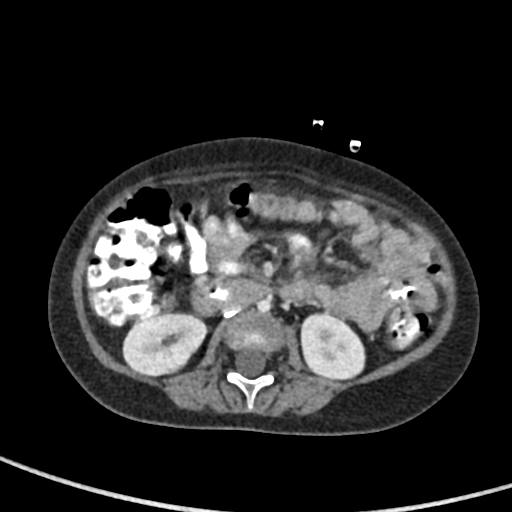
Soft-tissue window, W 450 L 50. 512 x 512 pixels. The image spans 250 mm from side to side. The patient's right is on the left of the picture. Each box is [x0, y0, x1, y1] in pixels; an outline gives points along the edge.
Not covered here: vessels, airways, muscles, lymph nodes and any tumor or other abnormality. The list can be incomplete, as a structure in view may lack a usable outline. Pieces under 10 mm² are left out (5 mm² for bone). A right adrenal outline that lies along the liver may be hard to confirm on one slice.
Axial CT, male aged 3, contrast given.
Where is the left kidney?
Outline 314,314 334,316 345,323 360,339 364,349 365,362 357,375 343,380 332,379 319,375 309,368 302,350 301,327 305,319.
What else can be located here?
- Spinal canal: outline 248,350 255,350 259,352 263,356 265,361 263,370 254,377 248,377 242,374 238,370 235,363 236,356 239,353
- Liver: [88, 290, 93, 308]
- Duodenum: outline 230,276 242,277 260,282 269,286 271,291 256,301 242,305 226,305 214,316 201,316 195,313 191,304 191,293 196,288 205,286 216,278
- Small intestine: outline 193,196 207,196 209,213 220,217 227,211 245,231 253,228 298,228 311,239 329,225 326,207 333,199 350,199 370,206 411,226 431,245 445,272 446,290 441,305 430,311 398,302 386,313 377,330 366,334 357,321 339,317 318,305 290,304 276,289 289,284 294,278 284,269 283,243 276,238 259,240 246,251 245,256 255,265 249,275 218,275 203,285 190,288 187,240 177,208 182,199 with a hole 347,224 356,225 350,237 353,250 371,266 348,284 333,287 317,272 317,251 331,234 333,226
- Large intestine: outline 148,184 171,191 176,217 184,233 182,302 172,312 157,313 132,325 115,327 96,315 94,291 86,285 86,264 103,218 125,197; outline 238,179 298,188 314,194 324,203 322,223 320,225 296,225 238,220 229,210 224,196 225,187; outline 400,305 409,306 427,312 433,316 433,321 426,333 414,345 402,352 395,352 391,351 384,345 383,332 384,323 391,311
- Right kidney: outline 163,314 195,316 205,324 205,335 197,350 181,369 159,375 141,374 133,370 124,358 124,339 139,322
- Bones: outline 230,372 238,373 248,380 255,380 261,376 271,375 273,377 273,381 267,385 263,385 255,393 251,404 252,406 250,408 248,406 248,396 238,385 228,380 227,376
- Skin surface: outline 243,136 308,144 373,165 420,194 457,237 469,260 478,289 477,340 471,359 458,381 419,415 389,429 340,436 168,427 114,413 96,401 65,366 50,331 48,287 58,247 80,209 108,181 142,160 188,144